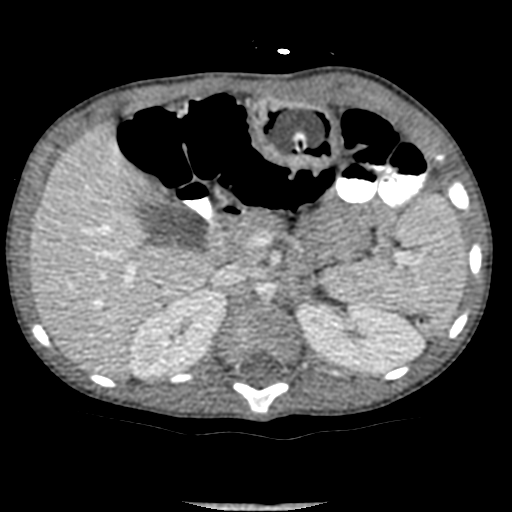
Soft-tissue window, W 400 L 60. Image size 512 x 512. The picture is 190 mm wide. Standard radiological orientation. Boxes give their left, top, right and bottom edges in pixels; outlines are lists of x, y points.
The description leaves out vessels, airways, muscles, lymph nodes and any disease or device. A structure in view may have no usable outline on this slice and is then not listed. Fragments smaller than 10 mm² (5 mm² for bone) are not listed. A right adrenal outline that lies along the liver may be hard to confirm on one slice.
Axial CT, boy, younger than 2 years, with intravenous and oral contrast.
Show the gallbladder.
Outline (153, 202) (180, 205) (199, 213) (206, 225) (207, 247) (200, 251) (165, 247) (153, 243) (146, 235) (141, 219) (143, 208).
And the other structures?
- Liver: outline (104, 120) (111, 121) (114, 143) (143, 201) (139, 215) (145, 237) (158, 248) (197, 253) (211, 265) (210, 276) (204, 283) (158, 304) (133, 327) (126, 346) (129, 375) (126, 381) (84, 371) (63, 355) (38, 313) (28, 267) (30, 226) (51, 167) (73, 141)
- Large intestine: outline (217, 91) (235, 92) (244, 98) (254, 143) (268, 158) (281, 164) (310, 168) (336, 163) (337, 175) (329, 190) (300, 211) (265, 210) (243, 205) (206, 181) (193, 180) (175, 189) (167, 189) (125, 159) (114, 133) (115, 123) (121, 116) (148, 106) (170, 104); left=373, top=217, right=395, bottom=254
- Right kidney: outline (202, 289) (221, 293) (227, 303) (207, 352) (191, 365) (163, 379) (144, 381) (134, 376) (128, 361) (130, 344) (138, 325) (167, 302)
- Small intestine: left=174, top=182, right=212, bottom=214; outline (339, 106) (370, 108) (396, 123) (425, 154) (430, 164) (431, 179) (402, 210) (376, 222) (370, 244) (362, 255) (346, 261) (316, 263) (302, 252) (292, 225) (297, 217) (329, 194) (339, 176) (341, 150) (336, 116)
- Duodenum: outline (229, 199) (237, 202) (242, 206) (245, 211) (230, 224) (224, 233) (222, 244) (227, 261) (224, 264) (217, 265) (213, 261) (209, 252) (209, 219) (215, 208) (222, 201)
- Pancreas: outline (255, 212) (265, 212) (279, 216) (286, 222) (286, 230) (280, 236) (275, 236) (263, 227) (252, 231) (245, 241) (246, 244) (255, 249) (264, 249) (265, 254) (255, 263) (238, 263) (231, 259) (226, 251) (226, 235) (231, 227) (244, 215)
- Spinal canal: left=240, top=352, right=279, bottom=386
- Stomach: outline (264, 96) (329, 108) (336, 131) (335, 157) (322, 165) (305, 165) (267, 154) (257, 140) (252, 117) (255, 102)
- Left kidney: outline (300, 304) (333, 307) (341, 311) (350, 305) (360, 305) (393, 313) (416, 329) (425, 340) (425, 347) (414, 358) (381, 375) (352, 371) (329, 361) (309, 344) (296, 316) (295, 310)
- Spleen: outline (433, 192) (441, 194) (454, 211) (467, 261) (463, 291) (449, 316) (348, 301) (325, 291) (320, 282) (324, 271) (399, 253) (403, 249) (398, 239) (400, 222) (415, 204)
- Bones: left=33, top=325, right=48, bottom=345; left=91, top=375, right=113, bottom=386; left=171, top=374, right=190, bottom=381; outline (237, 382) (245, 384) (255, 390) (262, 390) (277, 383) (284, 383) (288, 387) (284, 392) (277, 395) (271, 401) (267, 406) (265, 412) (259, 412) (252, 410) (249, 402) (241, 393) (234, 388) (233, 386); left=385, top=367, right=407, bottom=379; left=449, top=183, right=468, bottom=208; left=450, top=314, right=466, bottom=337; left=469, top=245, right=481, bottom=273
- Skin surface: outline (320, 66) (364, 70) (407, 92) (445, 127) (473, 171) (490, 222) (492, 269) (483, 314) (461, 353) (437, 377) (406, 397) (373, 411) (340, 417) (291, 417) (264, 422) (172, 418) (104, 403) (63, 382) (41, 361) (24, 337) (1, 270) (1, 265) (5, 265) (1, 229) (24, 164) (42, 134) (62, 114) (83, 100) (131, 82) (186, 74) (273, 73)